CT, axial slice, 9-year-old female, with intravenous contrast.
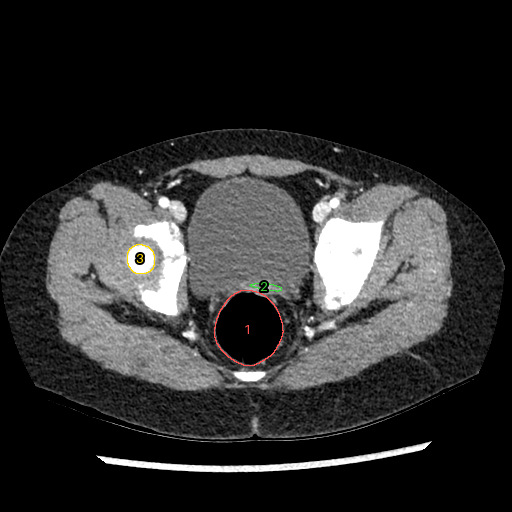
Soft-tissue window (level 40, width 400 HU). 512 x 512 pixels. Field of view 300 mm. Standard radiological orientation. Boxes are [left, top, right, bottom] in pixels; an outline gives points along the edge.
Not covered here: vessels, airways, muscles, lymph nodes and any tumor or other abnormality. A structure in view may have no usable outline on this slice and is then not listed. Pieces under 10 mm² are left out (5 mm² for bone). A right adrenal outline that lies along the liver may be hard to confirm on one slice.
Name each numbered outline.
1: rectum
2: uterus and cervix
3: right femoral head
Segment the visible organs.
Right femoral head: outline 136,244 148,246 153,251 154,265 153,268 146,273 135,273 128,266 127,252 129,248
Urinary bladder: outline 238,177 267,182 293,199 307,229 309,265 306,272 292,282 243,282 213,295 199,297 189,281 191,252 188,228 192,214 206,189
Rectum: outline 240,290 252,290 265,295 276,307 282,322 283,332 276,349 270,356 254,365 243,365 228,357 220,349 214,337 215,322 220,309 231,295
Uterus and cervix: [249, 283, 281, 291]
Other bones: outline 164,221 168,223 171,234 174,233 171,226 172,223 177,227 179,234 176,239 183,246 183,254 186,257 176,292 177,312 175,314 166,314 150,308 142,300 140,292 140,290 160,287 159,280 163,274 163,261 165,257 155,240 143,235 135,236 134,229 140,224 149,225; [235, 372, 264, 380]; outline 332,218 351,222 381,221 382,224 379,248 358,294 348,304 328,308 324,299 326,287 314,256 321,231
Skin surface: outline 228,128 295,132 392,160 441,186 482,221 497,246 503,273 489,344 478,370 468,381 397,415 334,435 288,441 259,438 194,441 167,437 114,419 51,393 33,379 16,343 1,298 1,245 22,214 44,194 103,162 164,140